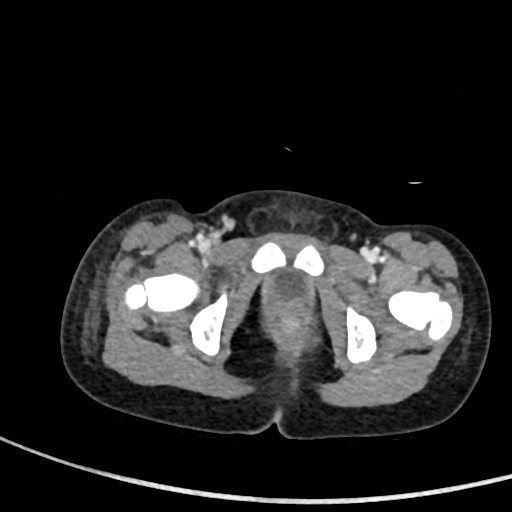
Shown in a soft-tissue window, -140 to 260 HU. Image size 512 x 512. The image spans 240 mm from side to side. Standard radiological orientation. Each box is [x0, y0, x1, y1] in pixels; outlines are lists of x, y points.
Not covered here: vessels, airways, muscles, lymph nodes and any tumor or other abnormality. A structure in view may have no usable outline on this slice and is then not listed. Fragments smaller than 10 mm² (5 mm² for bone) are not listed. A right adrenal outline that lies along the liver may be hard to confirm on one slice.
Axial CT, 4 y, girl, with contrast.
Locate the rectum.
At [276, 316, 304, 351].
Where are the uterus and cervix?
At [273, 305, 308, 318].
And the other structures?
- Right proximal femur: [125, 275, 197, 310]
- Urinary bladder: [268, 267, 310, 304]
- Left proximal femur: [388, 292, 451, 337]
- Other bones: outline 223,294 226,296 227,304 220,330 219,348 215,354 209,355 203,352 194,344 192,340 190,325 199,312 215,303; [252, 242, 285, 272]; [294, 245, 323, 276]; [346, 307, 376, 363]
- Skin surface: outline 254,190 302,192 348,205 381,222 436,226 452,234 468,249 487,285 491,332 477,383 454,414 437,425 410,433 298,442 271,432 223,435 147,421 98,403 76,385 61,354 62,312 76,268 98,233 117,215 147,200 168,199 200,209